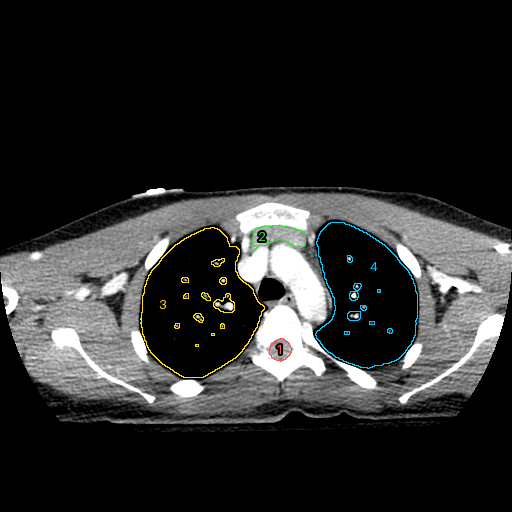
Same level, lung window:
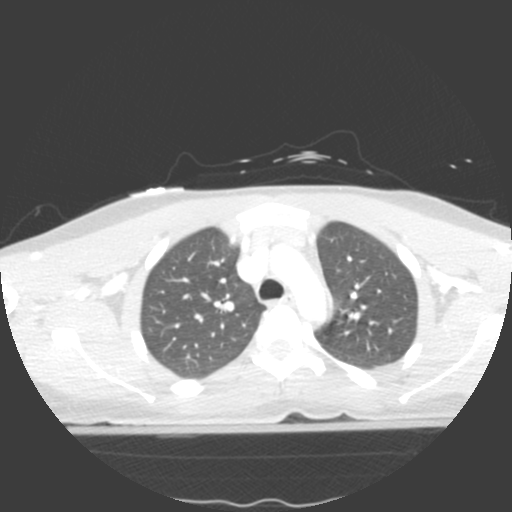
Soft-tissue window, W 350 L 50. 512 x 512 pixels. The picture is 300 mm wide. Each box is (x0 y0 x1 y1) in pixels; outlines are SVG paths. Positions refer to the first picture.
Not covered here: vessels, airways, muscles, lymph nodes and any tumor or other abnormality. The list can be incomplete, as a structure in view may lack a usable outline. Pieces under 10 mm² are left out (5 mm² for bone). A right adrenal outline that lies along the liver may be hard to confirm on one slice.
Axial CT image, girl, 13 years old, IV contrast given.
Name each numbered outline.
1: spinal canal
2: thymus
3: right lung
4: left lung
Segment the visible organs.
Right lung: outline M210 227L219 229L227 237L229 245L239 249L235 270L253 289L264 309L251 338L235 358L203 377H183L162 364L148 349L140 323L142 295L148 275L161 258L184 238Z with a hole M227 293L234 303L231 312L221 311L213 305L217 299L222 301Z
Thymus: (251 225 305 251)
Spinal canal: (269 338 291 361)
Esophagus: (284 293 292 303)
Left lung: outline M330 222L354 226L384 244L413 279L417 293L415 335L405 352L394 361L369 368L360 367L335 357L316 338V331L332 318L335 309L316 244L320 231Z with a hole M350 311H359L360 317L350 320L347 317Z
Bones: (2 286 18 312); outline M59 328H71L77 334L80 345L86 355L99 368L108 375L121 380L139 391L130 389L121 384L111 381L105 377H99V374L89 365L85 358L75 348L71 346H64L62 348L56 346L51 335L54 330Z; outline M133 331H137L143 340L147 361L143 360L134 349L131 340V334Z; (143 394 154 402); outline M164 239H166L168 242L164 251L150 267L146 268L145 262L148 255L153 248Z; (171 380 202 397); (236 203 309 232); outline M283 305L294 312L300 324L312 334L322 350L302 341V346L307 349V352L323 362L324 369L319 375L310 367L301 365L280 380L253 362V356L259 355L264 349L262 345L258 346L257 336L266 317L265 314Z with a hole M277 338L287 340L293 348L291 353L282 361L274 359L265 349Z; outline M338 362L353 366L366 373L374 380V387L365 388L356 383L348 375V372Z; outline M398 245L405 247L415 258L420 268L419 276H416L400 258L397 251Z; outline M494 314H498L502 317L498 334H496L493 337L485 339L471 355L456 369L432 384L415 391L403 403L400 401L399 399L404 394L411 392L417 388H420L424 384L440 376L454 364L457 363L472 347L480 324L488 316Z; (403 344 421 368)
Skin surface: outline M253 187H359L418 192L504 226L510 232L511 280L501 337L493 347L477 384L457 412H440L408 421L383 414L351 417L342 413L333 417H308L293 412L276 423H230L218 419L166 427H143L135 423L111 425L99 420L76 427L56 416L29 375L4 312L1 250L140 192L156 194L169 188L226 191Z